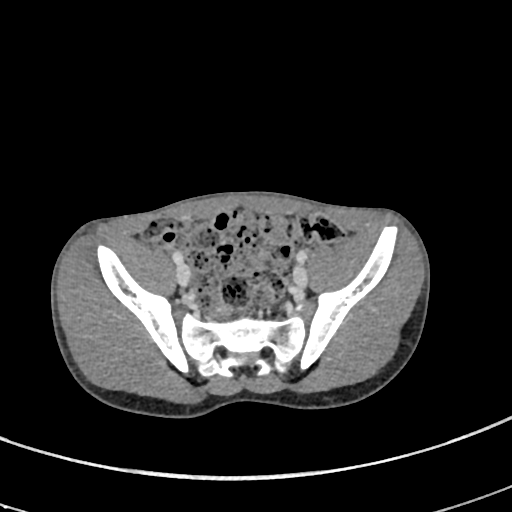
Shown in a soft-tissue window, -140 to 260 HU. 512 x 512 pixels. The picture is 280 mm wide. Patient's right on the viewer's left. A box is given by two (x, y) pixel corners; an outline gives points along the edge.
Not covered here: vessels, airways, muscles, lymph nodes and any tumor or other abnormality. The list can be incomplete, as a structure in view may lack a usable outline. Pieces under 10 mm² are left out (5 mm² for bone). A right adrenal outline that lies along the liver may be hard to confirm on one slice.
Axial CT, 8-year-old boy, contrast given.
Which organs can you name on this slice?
Small bowel and large bowel.
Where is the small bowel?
Outline (227, 209) (286, 216) (283, 240) (261, 265) (225, 273) (219, 278) (212, 303) (213, 316) (206, 321) (190, 289) (192, 271) (184, 256) (177, 250) (166, 254) (151, 247) (139, 238) (138, 233) (152, 220) (170, 217) (177, 222) (200, 221); area 22.6 cm².
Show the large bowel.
Outline (312, 212) (322, 212) (333, 218) (342, 226) (347, 236) (338, 241) (300, 247) (295, 252) (287, 293) (274, 307) (264, 309) (255, 306) (227, 316) (216, 314) (214, 303) (221, 279) (231, 273) (248, 272) (263, 266) (276, 248) (286, 241) (288, 221); area 15.1 cm².
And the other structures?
Bone: outline (389, 226) (396, 229) (396, 234) (391, 258) (382, 277) (348, 310) (314, 361) (303, 368) (302, 352) (299, 351) (282, 365) (283, 374) (277, 379) (260, 373) (258, 364) (232, 365) (228, 376) (218, 373) (204, 375) (200, 371) (200, 363) (187, 352) (187, 369) (180, 370) (165, 356) (139, 318) (111, 291) (98, 260) (100, 246) (110, 249) (140, 287) (163, 297) (169, 304) (180, 339) (182, 323) (187, 315) (201, 322) (220, 324) (241, 319) (283, 322) (298, 317) (303, 322) (307, 337) (319, 296) (348, 285) (364, 267) (382, 231) with a hole (216, 345) (223, 345) (229, 351) (228, 357) (219, 363) (211, 358) with a hole (265, 347) (273, 352) (267, 359) (260, 355)
Body surface (skin): outline (248, 190) (290, 194) (346, 207) (385, 208) (400, 214) (416, 230) (429, 261) (429, 298) (421, 335) (406, 364) (372, 395) (328, 409) (293, 409) (245, 401) (196, 417) (168, 419) (123, 411) (93, 397) (66, 366) (52, 323) (50, 286) (54, 266) (64, 245) (79, 228) (100, 218) (152, 210) (194, 196)